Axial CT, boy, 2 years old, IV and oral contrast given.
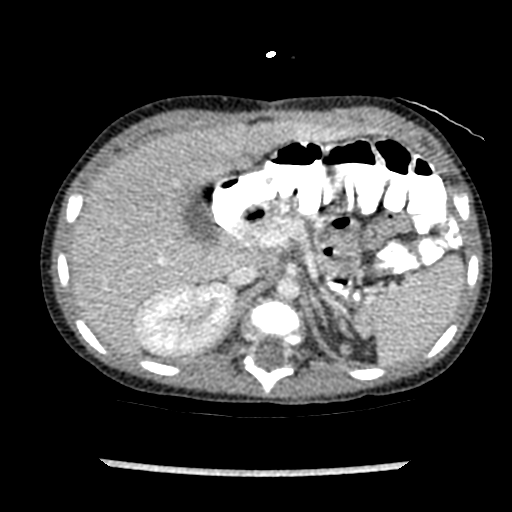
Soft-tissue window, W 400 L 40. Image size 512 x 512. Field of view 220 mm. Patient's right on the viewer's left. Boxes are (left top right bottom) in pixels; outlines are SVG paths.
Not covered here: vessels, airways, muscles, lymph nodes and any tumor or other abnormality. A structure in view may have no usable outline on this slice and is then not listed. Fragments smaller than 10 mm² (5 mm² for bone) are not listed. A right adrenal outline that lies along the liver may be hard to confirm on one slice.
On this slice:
| Label | Position |
|---|---|
| Liver | outline M282 121L369 126L385 131L364 132L338 139L278 140L241 166L200 180L184 203L182 222L186 232L204 245L223 242L246 246L260 256L259 265H242L217 276L171 283L148 294L133 309L131 317L134 338L142 350L141 354L128 355L105 343L82 313L73 285L74 230L91 185L127 154L162 138L204 128Z |
| Right kidney | outline M202 282H220L234 291L231 317L221 335L207 347L186 355L161 354L147 348L135 330L136 315L141 307L168 290Z |
| Gallbladder | (187 199 217 241) |
| Large bowel | outline M368 135L399 139L435 166L445 185L448 207L459 223L464 246L411 273L370 281L358 305H351L336 295L325 283L324 275L329 270L352 266L395 234L412 231L415 228L407 213L380 210L372 214L307 215L297 210L295 198L275 196L246 204L225 232L216 223L209 205L198 195L199 188L207 180L243 170L283 142L329 143Z |
| Duodenum | (232 200 270 243) |
| Vertebral canal | (256 337 282 370) |
| Pancreas | outline M276 211L294 214L303 222L312 247L317 279L312 277L304 251L296 239H289L275 247H267L264 244V236L267 227L270 223L272 215Z; outline M389 281H394L395 283L377 301L372 319L371 334L367 339L362 337L350 323L327 302L320 291L321 284L353 317L360 309L370 287Z |
| Small bowel | outline M381 213L403 215L410 226L392 232L381 242L361 252L349 263L321 270L308 224L309 220L336 215L368 218Z |
| Left adrenal | (310 294 326 326) |
| Left kidney | (340 344 349 353) |
| Spleen | outline M453 254L461 258L462 275L459 296L449 322L417 353L395 363H382L378 357L376 335V315L380 303L400 283Z |
| Bone | (57 254 68 285); (66 196 82 221); outline M78 320H81L89 329L104 349L105 353L98 351L83 337L77 327L76 322Z; (141 361 178 375); outline M247 356H251L255 366L261 368L268 373L283 367H290L293 371L289 375H285L278 379L267 392L258 379L245 368L246 365L244 360Z; (251 301 300 344); (350 368 383 379); outline M453 325L456 327V330L451 339L438 352L429 357L428 354L436 342L447 329Z; (454 195 468 219); (467 256 478 285) |
| Body surface (skin) | outline M200 94L260 99L390 96L423 114L441 131L479 195L489 227L492 251L491 286L483 315L463 350L443 372L408 391L341 403L297 406L209 403L131 389L103 374L71 348L50 316L40 271L44 227L61 184L96 137L121 116L157 100Z |